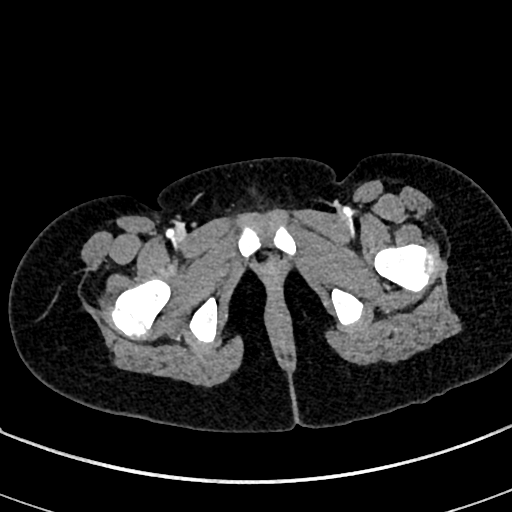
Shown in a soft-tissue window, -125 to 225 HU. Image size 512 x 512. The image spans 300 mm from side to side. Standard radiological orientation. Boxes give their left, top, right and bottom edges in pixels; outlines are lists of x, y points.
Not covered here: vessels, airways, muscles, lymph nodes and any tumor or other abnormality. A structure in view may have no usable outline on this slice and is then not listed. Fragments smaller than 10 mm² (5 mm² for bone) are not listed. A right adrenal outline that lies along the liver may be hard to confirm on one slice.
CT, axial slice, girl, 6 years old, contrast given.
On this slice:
The right proximal femur is at outline (155, 279) (161, 280) (168, 285) (170, 296) (155, 316) (148, 331) (141, 337) (131, 337) (124, 333) (112, 319) (112, 311) (116, 300) (126, 290). The left proximal femur is at outline (409, 244) (424, 247) (433, 259) (433, 269) (429, 280) (419, 291) (413, 291) (384, 277) (376, 270) (374, 265) (374, 258) (378, 252) (390, 248) (400, 248). Other bones at outline (210, 298) (213, 298) (216, 304) (216, 331) (213, 339) (211, 341) (205, 342) (199, 340) (195, 336) (190, 328) (190, 322) (194, 314); outline (246, 228) (249, 228) (255, 233) (260, 244) (255, 250) (247, 256) (242, 254) (238, 245); outline (281, 227) (288, 233) (295, 244) (295, 251) (292, 254) (279, 248) (274, 242) (276, 232); outline (335, 289) (350, 294) (361, 303) (361, 313) (355, 321) (348, 324) (343, 324) (340, 321) (332, 301) (332, 292). Outer skin contour: outline (391, 152) (426, 156) (454, 167) (478, 184) (510, 219) (511, 359) (493, 373) (430, 401) (364, 421) (323, 429) (298, 428) (274, 435) (238, 436) (159, 425) (84, 407) (48, 388) (21, 359) (8, 318) (12, 278) (34, 239) (67, 210) (111, 195) (126, 195) (148, 202) (188, 174) (231, 162) (293, 156) (316, 160) (338, 172) (345, 172) (368, 156).